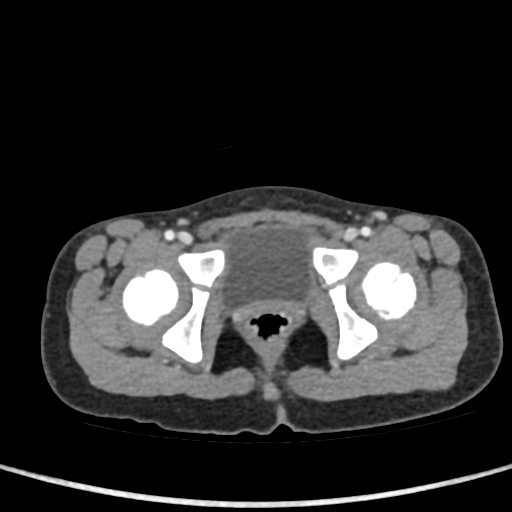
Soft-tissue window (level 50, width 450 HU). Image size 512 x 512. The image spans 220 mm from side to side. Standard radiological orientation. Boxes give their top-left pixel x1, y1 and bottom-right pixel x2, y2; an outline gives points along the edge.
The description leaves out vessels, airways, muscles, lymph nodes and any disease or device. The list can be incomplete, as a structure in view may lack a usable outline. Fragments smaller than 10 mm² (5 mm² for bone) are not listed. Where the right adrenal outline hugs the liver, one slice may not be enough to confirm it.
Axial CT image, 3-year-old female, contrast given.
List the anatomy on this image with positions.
Right proximal femur: x1=122 y1=269 x2=178 y2=325
Urinary bladder: outline [268, 229, 300, 230, 313, 235, 315, 289, 311, 302, 299, 306, 279, 300, 253, 301, 229, 315, 221, 315, 219, 286, 226, 263, 222, 237]
Rectum: x1=243 y1=309 x2=293 y2=358
Left proximal femur: x1=361 y1=262 x2=416 y2=319
Other bones: outline [213, 250, 222, 254, 223, 267, 214, 280, 203, 288, 207, 300, 199, 332, 201, 356, 196, 361, 190, 361, 167, 347, 163, 342, 163, 337, 189, 311, 192, 304, 192, 293, 195, 284, 180, 264, 180, 257, 185, 254, 198, 254]; outline [318, 248, 351, 250, 356, 254, 356, 260, 341, 280, 341, 284, 345, 290, 348, 305, 375, 328, 376, 336, 360, 351, 348, 358, 342, 358, 338, 353, 340, 326, 330, 294, 332, 286, 314, 265, 314, 252]
Outer skin contour: outline [254, 186, 307, 188, 347, 200, 435, 214, 462, 226, 477, 243, 487, 265, 501, 324, 501, 357, 489, 382, 474, 397, 443, 413, 339, 433, 180, 433, 132, 421, 96, 417, 67, 405, 50, 385, 40, 351, 46, 286, 62, 247, 87, 226, 108, 218, 174, 208]